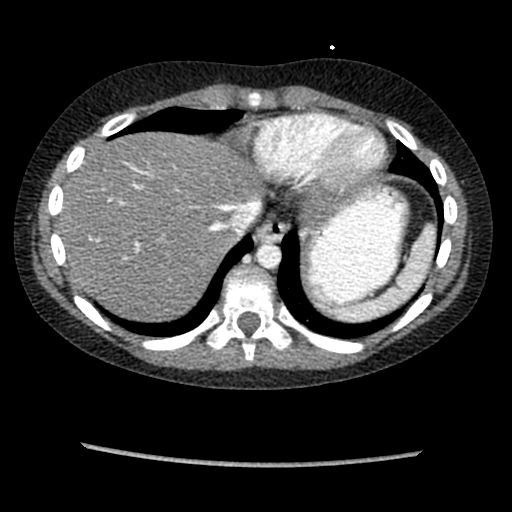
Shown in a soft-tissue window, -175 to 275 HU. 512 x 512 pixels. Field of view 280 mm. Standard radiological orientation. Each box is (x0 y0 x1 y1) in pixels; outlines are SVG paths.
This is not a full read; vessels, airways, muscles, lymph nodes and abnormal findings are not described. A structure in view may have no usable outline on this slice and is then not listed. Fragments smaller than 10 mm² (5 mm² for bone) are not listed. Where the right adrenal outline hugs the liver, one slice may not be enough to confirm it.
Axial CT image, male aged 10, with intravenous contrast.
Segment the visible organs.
Liver: outline M140 132L190 134L218 142L247 158L265 182L263 205L250 230L224 255L197 303L183 316L168 322L125 319L86 293L70 270L59 225L66 186L79 166L107 142Z
Right lung: outline M247 239L251 242V248L231 264L224 273L221 278V286L217 293V298L207 314L194 327L168 335H151L149 333H138L124 325L125 322L144 325L165 324L169 328L173 322H177L190 316L206 294L212 280L228 254L242 241Z; outline M168 108H186L189 110H205L211 112L237 110L240 115L226 125L205 131L186 132L172 131L168 129L127 131L133 124Z
Vertebral canal: (238 313 258 332)
Heart: outline M298 111L348 116L372 124L389 142L390 157L386 166L372 178L334 193L300 194L279 187L251 159L246 134L251 125L262 118Z
Esophagus: outline M269 221L279 222L283 227V232L278 240L274 242H263L259 240L257 237V229L261 224Z
Left lung: outline M290 232H294L297 237V271L301 291L315 312L331 322L345 325L368 324L383 318H386L388 321L380 328L369 333L340 337L315 329L312 322L307 318L304 320L298 319L288 308L278 289V272L282 261V241Z; outline M399 144H402L429 171L437 188V194L440 202L439 206L437 205L436 201L430 192L418 180L403 173H398L391 170L390 166L398 155Z
Stomach: outline M374 185H387L398 190L409 207L395 272L379 291L365 299L343 305L324 302L313 293L307 277V256L312 236L342 205Z
Spleen: outline M429 223L435 230L431 262L420 286L402 305L381 316L358 322L341 321L321 309V304L326 307L342 308L368 302L387 290L404 267L413 243Z
Bone: outline M57 185L62 191L61 209L57 213L52 214L48 209V200L51 191Z; (50 234 65 264); (66 147 84 171); outline M76 296L88 302L107 324L109 329H105L91 320L77 306L74 300Z; outline M124 114L133 115L132 119L128 124L118 131L109 135L102 134L104 126L110 120Z; outline M212 310L216 311L219 320L196 334L184 346L173 350H154L148 349L144 345V342L149 340L171 338L185 334L197 328L208 317Z; outline M242 272L251 274L257 282L266 283L271 289V307L273 309L271 319L285 331L282 336L291 340L285 347L277 348L264 336L253 337L260 326L261 319L257 312L250 310L243 311L236 319V324L243 337L232 336L219 349L208 343L211 333L226 318L223 309L228 291L227 284L232 276Z; (242 344 254 360); (249 93 259 105); outline M282 306L286 309L294 320L307 331L313 334H317L332 339L358 343L361 345V348L356 352L339 353L318 346L306 334L280 320L278 316L280 314Z; outline M389 121L401 126L411 135L416 146L414 149L404 144L391 132L387 123Z; outline M427 294L431 296V299L423 310L405 325L394 330L393 328L414 303L423 295Z; (430 159 446 184); (436 239 451 267); (444 196 457 223)
Body surface (skin): outline M311 58L365 62L405 78L439 106L471 150L489 197L492 243L483 288L465 318L425 350L380 371L324 385L273 390L214 389L148 377L85 353L50 327L32 306L20 281L14 257L13 227L18 193L30 158L64 109L103 78L142 64L197 60L264 65Z